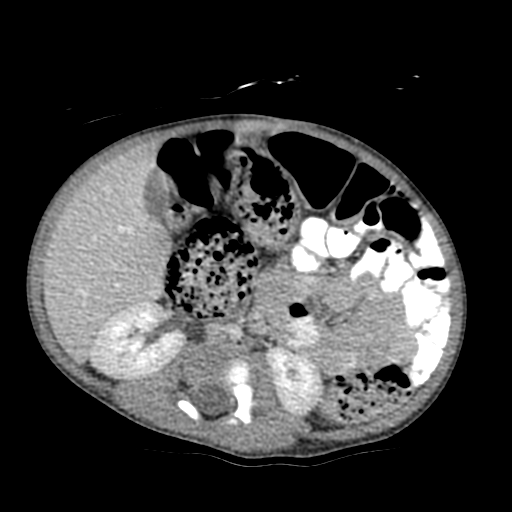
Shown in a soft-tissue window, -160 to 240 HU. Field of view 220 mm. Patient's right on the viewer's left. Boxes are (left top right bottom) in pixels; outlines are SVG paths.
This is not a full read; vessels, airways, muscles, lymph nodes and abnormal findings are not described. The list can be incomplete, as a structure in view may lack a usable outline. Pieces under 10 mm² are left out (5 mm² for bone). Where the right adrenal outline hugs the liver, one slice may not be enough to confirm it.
Pediatric CT, axial slice, male under 2 years old, IV and oral contrast given.
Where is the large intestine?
Outline M213 128L305 132L351 152L391 181L386 191L365 203L363 215L355 224L333 223L327 211L319 213L304 208L297 236L287 252L273 255L260 249L262 262L243 325L232 319L201 321L169 308L164 302L165 266L172 238L164 221L169 202L168 181L156 162L158 152L170 136H182L193 144L199 133Z; outline M386 362L399 364L410 376L414 392L404 405L387 415L360 425L330 423L318 414L317 410L322 404L328 383L334 375L356 369H369Z; about 59.2 cm² on this slice.
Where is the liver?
Outline M156 139L154 163L145 172L140 201L146 215L160 224L170 239L161 294L128 303L104 319L93 333L87 358L79 364L56 338L48 317L43 270L50 240L67 204L87 180L121 155Z; about 30.8 cm² on this slice.
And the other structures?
- Right kidney: outline M145 301L159 304L166 312L165 320L153 328L133 327L119 340L120 350L125 355L135 354L175 329L185 336L183 347L164 368L146 377L119 379L101 373L90 362V351L99 328L121 310Z; about 8.2 cm² on this slice
- Gallbladder: (142 166 167 220); about 2.0 cm² on this slice
- Small intestine: outline M393 182L419 206L427 219L445 264L450 291L449 326L443 353L429 378L417 390L411 373L393 359L337 371L324 379L321 369L311 357L245 328L264 261L260 250L272 256L286 254L298 238L305 209L317 214L327 213L334 225L354 226L362 220L366 204L383 196Z; about 50.3 cm² on this slice
- Left kidney: outline M274 347L305 356L319 369L323 388L322 398L318 406L309 414L304 416L296 415L288 411L280 403L274 378L266 358L268 350Z; about 5.1 cm² on this slice
- Skeleton: (178 400 197 418); (229 364 251 423)
- Outer skin contour: outline M234 114L307 122L358 140L388 160L407 178L434 210L449 236L465 292V321L457 357L435 398L410 423L387 437L305 457H243L151 429L113 409L67 377L38 339L28 306L30 257L40 221L61 186L87 160L123 138L167 124Z